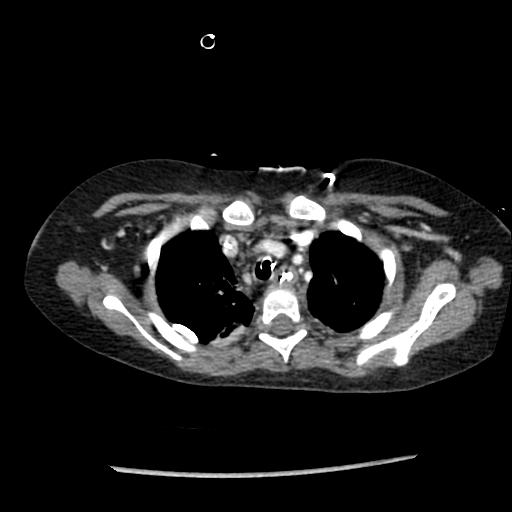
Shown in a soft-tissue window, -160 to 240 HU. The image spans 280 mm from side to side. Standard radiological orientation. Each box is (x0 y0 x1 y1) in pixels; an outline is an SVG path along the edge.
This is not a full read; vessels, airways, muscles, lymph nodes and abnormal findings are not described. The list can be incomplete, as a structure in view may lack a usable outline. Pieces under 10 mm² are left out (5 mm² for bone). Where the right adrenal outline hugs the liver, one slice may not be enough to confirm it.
Axial CT image, female aged 8, IV and oral contrast given.
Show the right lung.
Outline M188 231L210 232L215 237L233 273V281L222 274L221 283L225 282L241 293L253 307L248 323L234 319L205 343L188 326L167 317L156 289L162 249Z.
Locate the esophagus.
At (274 265 297 286).
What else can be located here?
- Spinal canal: (270 314 292 335)
- Left lung: outline M326 232H340L363 245L375 255L383 273L377 307L367 320L347 331L334 329L315 316L308 307V289L314 276L310 248Z
- Skeleton: outline M108 295L117 298L129 314L152 338L178 355L180 359H175L152 343L142 334L135 323L123 312L113 308H107L103 304V300Z; (147 239 161 264); outline M150 314H155L159 316L170 327L174 328L181 338L186 343L190 344L193 347V349L191 351L181 349L167 340L161 334L154 322L150 318Z; (190 215 207 228); (223 201 253 224); outline M303 329L306 331L305 335L291 348L286 360H284L282 354L279 351L259 337L260 334H267L270 337L281 340L290 337Z; (262 290 299 323); (290 196 324 220); (336 221 361 239); outline M442 284H451L455 289V295L437 311L431 323L416 337L410 346L406 356L407 360L404 363L399 365L394 361L398 349L394 345L377 351L360 364L357 362L358 356L365 349L380 344L405 332L416 323L420 318L428 297L439 285Z; outline M383 313L390 315L385 325L374 336L370 338H363L362 334L366 324L371 322L380 314Z; (380 250 395 282)
- Outer skin contour: outline M357 158L392 160L433 174L478 201L510 227V298L490 353L473 367L424 387L388 393H324L185 384L140 371L84 347L56 328L38 310L26 291V259L41 225L74 188L103 170L144 159H174L221 169H255L284 166L324 168Z